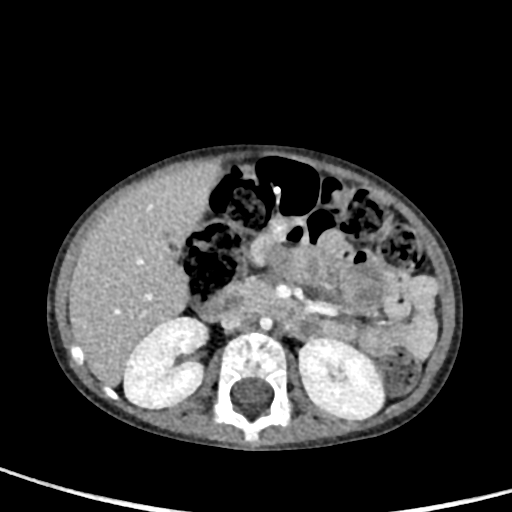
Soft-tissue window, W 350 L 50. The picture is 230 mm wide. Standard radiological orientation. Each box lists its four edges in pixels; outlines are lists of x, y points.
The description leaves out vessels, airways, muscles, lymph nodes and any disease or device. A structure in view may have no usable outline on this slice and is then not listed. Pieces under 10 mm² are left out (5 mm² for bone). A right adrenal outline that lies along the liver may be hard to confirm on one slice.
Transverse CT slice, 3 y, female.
Outlined structures:
Spinal canal: outline (248, 377) (261, 378) (265, 380) (271, 387) (271, 399) (267, 407) (262, 411) (244, 411) (240, 409) (234, 402) (232, 396) (233, 385) (238, 380)
Liver: outline (212, 160) (220, 162) (219, 170) (191, 226) (181, 239) (169, 235) (160, 244) (182, 271) (187, 289) (185, 305) (178, 314) (158, 323) (131, 347) (118, 384) (109, 387) (86, 361) (72, 326) (69, 289) (80, 248) (100, 216) (124, 195) (178, 168); about 36.3 cm² on this slice
Gallbladder: left=162, top=237, right=181, bottom=254
Pancreas: outline (245, 278) (256, 278) (263, 280) (272, 287) (273, 292) (266, 297) (252, 297) (246, 295) (240, 287) (241, 281); about 1.1 cm² on this slice
Duodenum: outline (236, 283) (240, 291) (248, 298) (262, 300) (286, 299) (297, 303) (309, 315) (321, 321) (321, 329) (318, 335) (306, 341) (300, 341) (293, 337) (274, 317) (251, 310) (237, 311) (213, 322) (204, 321) (200, 317) (200, 312); about 5.5 cm² on this slice
Small intestine: outline (269, 153) (308, 162) (345, 183) (328, 207) (333, 224) (353, 247) (369, 249) (392, 272) (419, 272) (435, 277) (438, 282) (434, 299) (438, 336) (425, 362) (422, 363) (407, 349) (391, 348) (374, 357) (343, 339) (320, 336) (326, 318) (340, 317) (342, 309) (337, 302) (311, 299) (300, 285) (267, 279) (265, 265) (249, 266) (249, 242) (268, 231) (277, 217) (276, 190) (253, 163); about 37.7 cm² on this slice
Large intestine: outline (238, 163) (253, 165) (271, 185) (276, 197) (276, 214) (266, 230) (247, 240) (238, 278) (200, 310) (194, 310) (188, 307) (186, 276) (177, 258) (183, 252) (185, 239) (220, 173) (226, 166); outline (352, 184) (371, 189) (396, 211) (400, 223) (411, 226) (417, 232) (424, 247) (424, 258) (418, 267) (408, 271) (390, 269) (379, 259) (374, 240) (354, 242) (337, 227) (330, 204) (345, 186); outline (393, 350) (405, 351) (413, 355) (418, 360) (421, 367) (420, 377) (416, 387) (409, 393) (398, 397) (389, 397) (386, 394) (378, 369) (378, 362) (380, 358); about 29.3 cm² on this slice
Right kidney: outline (176, 317) (191, 317) (207, 326) (207, 341) (191, 353) (179, 354) (173, 363) (176, 366) (183, 362) (199, 362) (203, 366) (203, 379) (193, 393) (173, 405) (155, 409) (136, 405) (126, 398) (123, 389) (123, 373) (128, 356) (150, 332); about 11.4 cm² on this slice
Left kidney: outline (318, 338) (344, 342) (372, 360) (384, 397) (383, 405) (376, 413) (359, 420) (346, 419) (323, 410) (311, 400) (300, 377) (298, 355) (303, 345); about 10.9 cm² on this slice
Skeleton: left=72, top=348, right=81, bottom=358; outline (250, 334) (261, 334) (279, 346) (284, 357) (285, 394) (289, 409) (284, 424) (267, 425) (252, 439) (248, 438) (240, 427) (219, 421) (216, 413) (222, 365) (228, 347) (232, 342) with a hole (245, 376) (267, 381) (274, 390) (270, 413) (253, 423) (249, 423) (236, 413) (229, 399) (231, 385)
Outer skin contour: outline (236, 143) (316, 151) (361, 166) (408, 197) (445, 242) (461, 287) (459, 347) (452, 368) (437, 394) (402, 425) (374, 437) (322, 448) (287, 451) (223, 449) (172, 439) (125, 423) (86, 398) (62, 370) (48, 334) (47, 294) (56, 255) (77, 218) (107, 189) (140, 168) (186, 150)